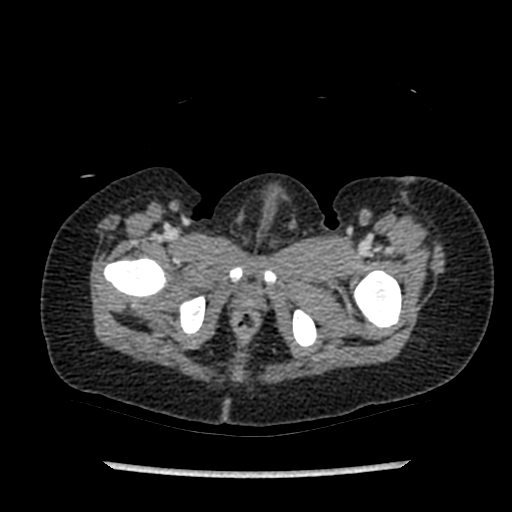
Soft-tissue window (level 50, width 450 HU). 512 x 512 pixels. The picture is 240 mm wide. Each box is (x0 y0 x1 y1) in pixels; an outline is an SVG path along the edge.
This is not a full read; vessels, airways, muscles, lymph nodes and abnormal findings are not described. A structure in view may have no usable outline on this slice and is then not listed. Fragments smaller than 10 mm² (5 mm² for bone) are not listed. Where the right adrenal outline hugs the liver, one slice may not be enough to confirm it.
CT, axial slice, 2 y, boy, contrast-enhanced.
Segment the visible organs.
| Organ or tissue | Where |
|---|---|
| Rectum | (231 306 260 344); 1.8 cm² |
| Right proximal femur | (104 258 166 296); 4.2 cm² |
| Left proximal femur | (354 271 401 327); 4.4 cm² |
| Other bones | (180 297 204 334); (230 268 242 280); (264 271 275 281); (292 310 316 346) |
| Skin surface | outline M152 167L177 173L206 205L215 202L240 182L266 173L295 179L324 203L348 184L369 177L421 176L446 184L474 210L492 255L493 301L479 345L459 373L428 392L337 417L272 427L190 422L72 387L61 378L50 360L41 324V285L50 247L64 221L92 194L116 179Z |